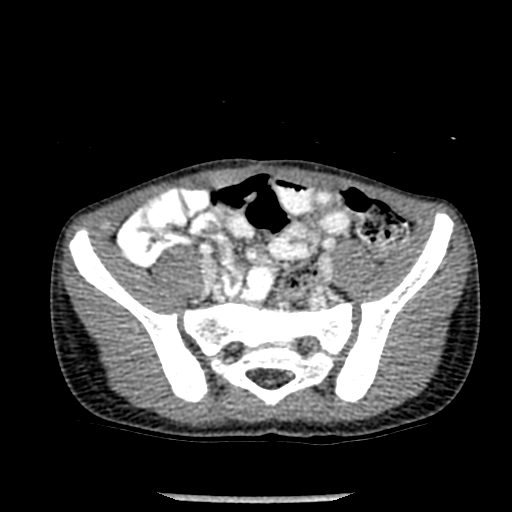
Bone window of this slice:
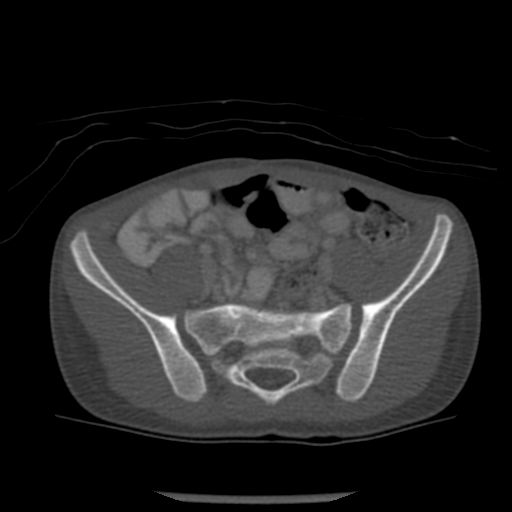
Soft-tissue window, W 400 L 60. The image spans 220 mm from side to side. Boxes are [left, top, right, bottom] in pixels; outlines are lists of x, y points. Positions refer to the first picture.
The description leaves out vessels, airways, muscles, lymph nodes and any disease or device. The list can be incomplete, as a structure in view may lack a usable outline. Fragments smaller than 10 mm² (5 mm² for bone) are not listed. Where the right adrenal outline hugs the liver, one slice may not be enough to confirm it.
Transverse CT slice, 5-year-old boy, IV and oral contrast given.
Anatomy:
[{"structure": "small bowel", "location": ["outline 257,172 332,189 337,208 351,219 346,231 324,235 310,259 284,269 277,278 273,293 263,302 247,304 226,297 216,247 208,239 169,247 149,268 130,263 119,252 116,234 120,226 137,207 155,194 175,186 214,186"]},
{"structure": "large bowel", "location": ["outline 346,184 356,185 385,201 408,220 409,240 398,256 386,261 379,261 360,241 354,230 354,219 339,207 335,197 337,188"]},
{"structure": "bone", "location": ["outline 81,230 87,232 93,252 105,269 130,296 157,314 176,315 176,326 183,345 203,370 207,390 199,400 188,401 174,393 143,324 127,308 99,290 79,272 69,244", "outline 224,303 306,314 325,312 348,303 352,307 352,327 319,383 291,391 274,404 267,404 247,388 231,383 223,371 213,369 199,344 184,327 183,317 187,310 with a hole 308,334 316,336 321,344 316,353 305,360 290,349 290,344 295,336 with a hole 232,340 242,341 248,349 240,360 226,367 220,363 223,355 220,348 with a hole 259,366 289,369 296,376 276,390 263,389 244,373", "outline 437,213 444,213 453,223 442,260 414,296 396,313 380,354 375,376 366,392 356,401 345,401 335,391 336,380 357,341 362,317 361,305 385,297 403,281 421,255 431,235"]},
{"structure": "body surface (skin)", "location": ["outline 220,159 318,162 395,188 439,198 460,213 471,234 477,257 480,324 468,375 446,406 419,421 362,436 198,438 167,435 108,421 90,412 76,399 60,369 50,323 52,259 63,227 75,213 98,200 163,174"]}]